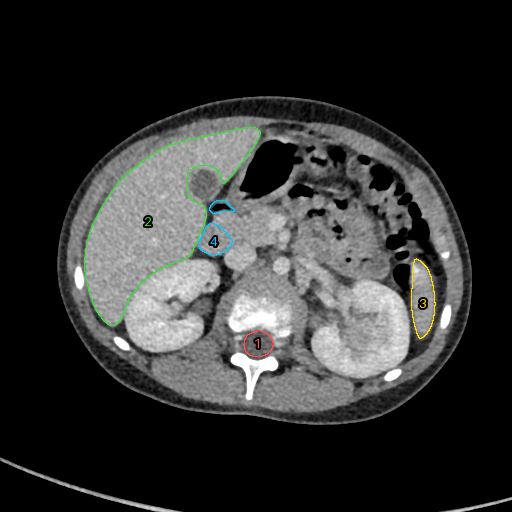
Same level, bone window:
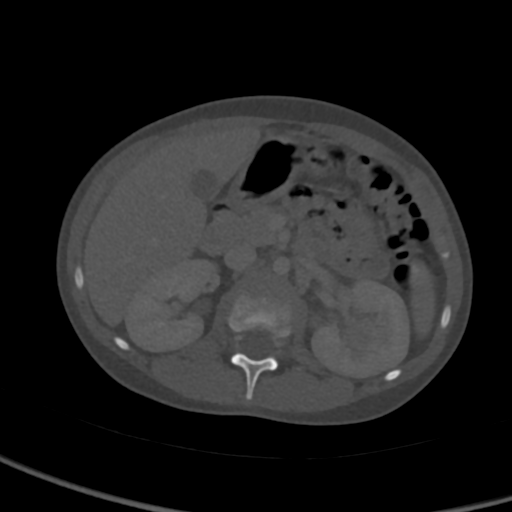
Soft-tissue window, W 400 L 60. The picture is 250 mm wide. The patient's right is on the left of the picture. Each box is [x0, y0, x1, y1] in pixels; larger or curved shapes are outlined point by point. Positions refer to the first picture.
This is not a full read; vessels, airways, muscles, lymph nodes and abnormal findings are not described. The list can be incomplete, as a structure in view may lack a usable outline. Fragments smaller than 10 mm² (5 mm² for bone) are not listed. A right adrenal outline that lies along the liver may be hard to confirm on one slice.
Transverse CT slice, 5 y, female, with contrast.
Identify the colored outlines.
1: spinal canal
2: liver
3: spleen
4: duodenum
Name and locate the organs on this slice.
Liver: outline 246,127 257,128 259,137 224,183 217,170 208,165 198,165 187,174 187,193 204,206 206,213 190,255 150,275 132,294 120,320 115,325 107,324 90,297 84,257 90,229 110,192 130,170 170,144; 36.6 cm²
Right kidney: outline 191,259 213,262 217,271 205,283 191,285 169,297 166,302 172,309 172,319 183,319 188,311 198,314 203,322 201,334 194,341 169,350 150,351 141,347 130,337 125,323 130,301 139,288 154,275; 12.0 cm²
Gallbladder: outline 201,166 212,168 217,173 219,178 219,187 215,196 207,201 198,201 194,199 190,195 188,190 188,178 190,173 194,169; 2.2 cm²
Duodenum: outline 209,223 214,223 221,227 232,240 230,246 226,250 216,255 208,254 202,251 198,246 204,229; [209, 200, 234, 213]; 2.5 cm²
Pancreas: outline 262,207 267,207 272,210 267,217 267,227 277,237 277,240 273,243 264,245 235,243 229,232 213,218 214,216 222,213 244,214; 3.8 cm²
Stomach: outline 273,136 306,140 319,146 330,160 330,172 323,176 299,174 272,200 251,208 234,207 227,197 231,185 257,145; 10.6 cm²
Spinal canal: outline 257,330 267,333 271,337 273,342 271,350 267,354 262,356 249,355 245,351 243,345 246,335
Small intestine: outline 299,182 323,194 350,196 362,205 375,223 380,245 389,260 389,271 384,277 348,277 317,258 293,252 297,226 282,204 281,196; 15.9 cm²
Left kidney: outline 364,279 382,284 400,297 408,316 409,337 406,352 396,365 374,375 356,377 333,371 317,358 311,346 315,331 308,322 310,318 317,317 323,324 335,326 345,339 351,319 374,319 378,315 376,311 356,311 350,300 352,285; 15.1 cm²
Large intestine: outline 333,146 341,146 353,155 364,154 384,165 395,173 400,183 417,201 430,230 429,240 417,247 431,258 433,268 419,257 414,257 410,281 406,287 399,288 395,284 391,275 392,258 384,242 380,221 366,206 358,182 350,179 345,168 331,159 328,150; 13.3 cm²
Spleen: outline 416,258 420,260 429,271 433,285 435,302 431,326 427,333 421,338 419,338 416,333 411,310 412,272 413,262; 3.6 cm²
Bones: [74, 268, 83, 286]; [115, 338, 127, 349]; outline 243,297 255,302 262,308 273,307 276,309 282,309 287,312 288,318 280,319 277,322 276,327 279,330 285,328 288,330 288,333 286,335 280,336 273,330 261,325 256,325 239,331 234,330 230,326 229,318 236,303; outline 236,353 244,354 253,360 260,360 270,356 274,358 277,363 274,369 264,370 259,374 253,387 251,396 249,398 246,395 246,374 240,366 236,365 231,360 231,358; [386, 370, 399, 380]; [440, 307, 450, 326]
Skin surface: outline 248,96 319,100 347,108 379,123 409,143 428,162 455,208 471,263 471,299 463,333 447,361 431,380 411,398 383,415 351,423 306,424 174,407 142,395 112,377 87,350 68,317 58,285 58,242 66,210 90,169 122,140 153,122 201,104